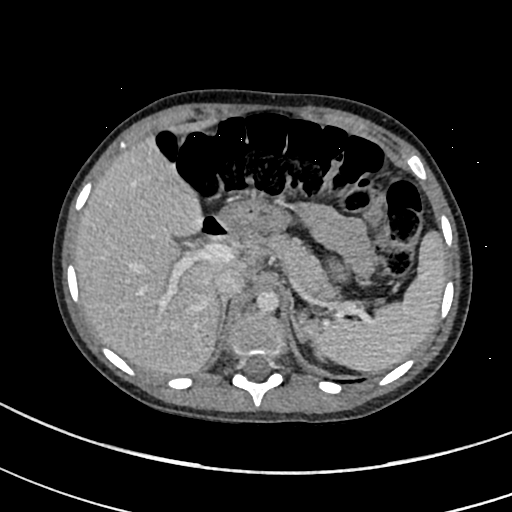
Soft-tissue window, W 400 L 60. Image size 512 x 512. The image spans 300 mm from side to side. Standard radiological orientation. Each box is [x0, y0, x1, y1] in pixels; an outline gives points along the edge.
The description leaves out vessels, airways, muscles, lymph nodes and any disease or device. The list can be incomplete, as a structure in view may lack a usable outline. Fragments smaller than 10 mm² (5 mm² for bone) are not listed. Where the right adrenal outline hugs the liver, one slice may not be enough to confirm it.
Transverse CT slice, female, 10 years old, with contrast.
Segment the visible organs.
The spinal canal is at [243, 354, 271, 381]. Liver at outline 142,139 200,207 201,220 197,231 187,236 172,237 181,248 171,264 176,274 183,275 199,261 226,264 250,248 266,253 240,291 218,299 219,315 211,353 201,368 186,374 148,369 117,353 93,329 80,299 75,245 84,207 109,165; outline 213,118 218,119 214,123 205,127 182,132 175,132 170,128 171,126 179,124 197,122. Spleen: outline 433,229 440,233 443,245 443,294 435,323 415,350 387,369 361,371 330,359 313,345 303,329 310,318 372,320 377,308 401,302 416,276 422,238. The stomach is at [218, 199, 293, 235]; [323, 255, 350, 286]. Pancreas at outline 278,233 295,236 313,252 340,295 341,298 339,300 324,301 315,298 304,291 290,277 285,271 279,256 261,242 261,239 265,236. Duodenum at [201, 214, 238, 242]. Small intestine at outline 374,188 383,191 383,212 372,244 372,254 377,266 369,284 363,287 356,282 342,257 326,249 307,231 292,211 290,204 297,201 321,202 330,204 349,216 358,217 372,205. Large intestine at outline 260,111 280,111 333,124 380,144 385,150 386,160 383,169 373,178 370,205 359,213 348,213 325,195 272,197 254,193 232,193 204,202 177,179 147,138 160,130 182,134 208,128 230,115; outline 399,176 409,178 417,185 423,200 424,221 412,268 401,277 393,277 383,270 376,259 374,245 383,221 386,188 392,179. Right adrenal gland: [217, 299, 226, 340]. Left adrenal gland at outline 286,290 289,290 293,296 294,309 303,308 310,312 300,327 306,338 306,342 301,343 295,333 289,313 290,299 288,297. Skeleton: [67, 266, 77, 300]; [76, 184, 90, 209]; outline 104,349 108,349 123,360 133,373 129,374 111,362 105,355 103,351; [169, 378, 191, 389]; outline 275,373 281,376 281,382 276,386 268,389 262,395 258,405 255,404 252,395 247,390 238,387 233,383 233,378 237,374 243,376 249,382 259,384 266,382; [319, 381, 340, 393]; outline 410,360 412,361 412,364 404,373 386,384 380,384 380,382 390,372; [408, 156, 425, 178]; [441, 216, 451, 244]; [442, 282, 453, 316]. Outer skin contour: outline 213,88 323,94 367,104 404,125 427,149 445,178 463,217 471,251 472,285 467,316 459,338 444,362 417,388 387,407 356,421 328,425 296,422 247,425 174,415 144,405 113,384 89,362 68,333 54,292 52,249 60,209 76,174 102,141 138,110 171,94.